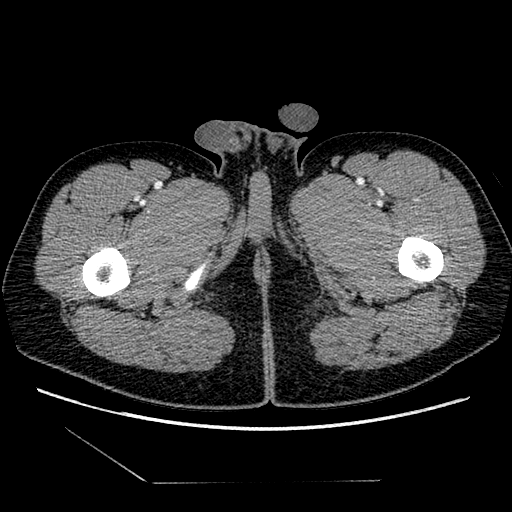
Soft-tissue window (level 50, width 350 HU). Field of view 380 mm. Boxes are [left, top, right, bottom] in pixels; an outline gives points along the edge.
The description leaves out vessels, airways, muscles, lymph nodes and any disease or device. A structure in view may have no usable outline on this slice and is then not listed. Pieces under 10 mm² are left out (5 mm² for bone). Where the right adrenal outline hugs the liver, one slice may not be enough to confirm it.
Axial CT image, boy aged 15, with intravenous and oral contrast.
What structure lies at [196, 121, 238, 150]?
Gonad.
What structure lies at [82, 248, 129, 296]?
Upper right femur.
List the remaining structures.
- Upper left femur: [398, 237, 443, 280]; area 8.8 cm²
- Remaining bones: [186, 269, 201, 288]
- Body surface (skin): outline 293,103 305,104 315,112 315,123 302,140 306,149 341,134 401,132 440,144 470,170 511,243 510,293 499,332 487,348 424,385 379,401 331,409 285,409 266,405 247,411 186,411 134,401 40,365 21,352 2,297 1,279 36,198 60,166 86,150 119,142 151,140 192,146 198,129 214,120 246,122 272,130 279,125 281,109